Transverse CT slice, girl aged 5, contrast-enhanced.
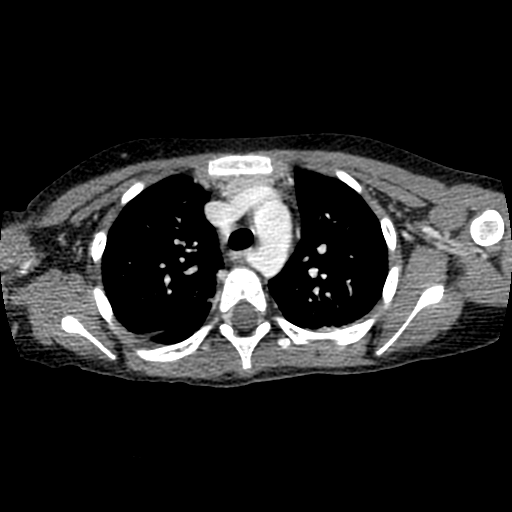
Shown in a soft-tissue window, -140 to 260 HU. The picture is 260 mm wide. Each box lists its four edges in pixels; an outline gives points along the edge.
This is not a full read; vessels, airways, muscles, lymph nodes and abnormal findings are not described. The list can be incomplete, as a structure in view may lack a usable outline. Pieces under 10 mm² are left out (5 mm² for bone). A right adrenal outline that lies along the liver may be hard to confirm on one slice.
Structures:
| Organ or tissue | Where |
|---|---|
| Right lung | outline (172, 176) (185, 176) (207, 194) (201, 213) (215, 231) (215, 248) (221, 266) (213, 273) (213, 291) (203, 303) (208, 305) (208, 309) (201, 323) (183, 339) (162, 341) (160, 337) (172, 325) (151, 331) (132, 331) (120, 320) (106, 291) (102, 261) (110, 230) (125, 207) (145, 190) with a hole (174, 214) (182, 218) (179, 230) (173, 227) (177, 224) with a hole (175, 237) (189, 244) (196, 239) (198, 250) (184, 254) (179, 246) (173, 244) with a hole (193, 263) (197, 263) (200, 269) (191, 276) (185, 276) (181, 271) with a hole (167, 271) (172, 277) (170, 296) (164, 294) (161, 281); 35.0 cm² |
| Spinal canal | left=231, top=303, right=256, bottom=330 |
| Left lung | outline (301, 172) (313, 172) (337, 180) (353, 190) (376, 218) (385, 242) (387, 271) (380, 295) (365, 313) (339, 324) (329, 321) (310, 327) (293, 323) (284, 315) (268, 285) (283, 270) (302, 238) (302, 216) (296, 193) (296, 175) with a hole (322, 242) (328, 246) (328, 251) (320, 255) (315, 248) with a hole (311, 265) (324, 271) (328, 277) (325, 280) (311, 279) (307, 275) with a hole (348, 277) (352, 279) (354, 289) (351, 297) (344, 284) with a hole (315, 285) (320, 286) (322, 301) (317, 308) (315, 298) (312, 302) (307, 301); 30.3 cm² |
| Bones | outline (66, 316) (72, 316) (75, 318) (114, 357) (111, 358) (85, 336) (79, 333) (67, 332) (64, 330) (61, 326) (61, 321); left=91, top=232, right=105, bottom=260; left=93, top=288, right=111, bottom=321; left=122, top=183, right=143, bottom=202; outline (208, 326) (209, 328) (198, 346) (191, 353) (175, 360) (152, 361) (142, 357) (138, 353) (140, 350) (154, 350) (157, 348) (177, 344) (186, 340) (202, 328); left=208, top=155, right=272, bottom=175; left=220, top=269, right=265, bottom=311; outline (264, 322) (267, 322) (269, 324) (269, 328) (253, 347) (249, 357) (250, 366) (248, 368) (244, 368) (238, 350) (221, 332) (222, 331) (220, 329) (220, 326) (222, 324) (227, 324) (230, 326) (233, 331) (233, 335) (237, 338) (249, 338) (255, 334) (258, 326); outline (279, 318) (299, 328) (318, 333) (327, 333) (336, 329) (343, 329) (352, 325) (360, 324) (368, 320) (373, 321) (367, 331) (357, 341) (347, 343) (341, 346) (335, 338) (308, 338) (304, 341) (304, 343) (295, 343) (279, 324); left=279, top=339, right=289, bottom=347; left=337, top=172, right=361, bottom=191; outline (436, 285) (440, 285) (443, 288) (443, 294) (441, 299) (435, 303) (428, 304) (422, 307) (409, 321) (393, 342) (386, 349) (378, 354) (377, 351) (389, 341) (407, 321) (422, 293) (428, 288); left=381, top=218, right=396, bottom=249; left=383, top=267, right=398, bottom=306; left=470, top=209, right=504, bottom=246 |
| Skin surface | outline (310, 132) (372, 138) (452, 168) (481, 174) (497, 183) (510, 207) (507, 211) (511, 229) (511, 282) (510, 304) (490, 342) (464, 353) (380, 371) (301, 375) (236, 387) (133, 381) (76, 367) (52, 367) (29, 359) (19, 349) (1, 304) (2, 216) (29, 202) (83, 160) (122, 142) (140, 138) (219, 139) |